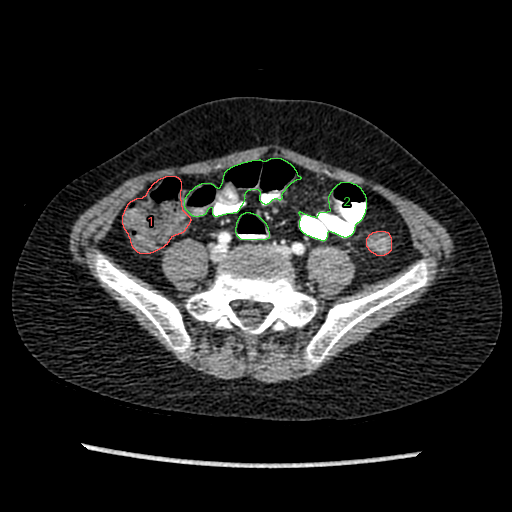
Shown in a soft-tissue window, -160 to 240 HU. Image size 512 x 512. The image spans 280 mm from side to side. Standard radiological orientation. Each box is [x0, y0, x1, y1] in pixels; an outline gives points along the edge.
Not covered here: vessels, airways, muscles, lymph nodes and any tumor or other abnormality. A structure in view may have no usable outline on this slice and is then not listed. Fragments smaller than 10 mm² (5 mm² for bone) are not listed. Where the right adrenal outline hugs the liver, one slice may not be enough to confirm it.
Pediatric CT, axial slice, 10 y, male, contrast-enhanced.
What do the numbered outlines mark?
1: large intestine
2: small intestine
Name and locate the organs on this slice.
| Label | Position |
|---|---|
| Small intestine | outline 270,158 281,158 287,161 301,177 285,189 280,200 275,198 264,204 259,200 260,192 257,189 251,189 245,193 244,201 237,212 214,216 210,207 205,214 193,216 185,209 184,199 195,186 211,183 218,188 224,172 230,167 242,162 259,159 265,161; outline 245,212 250,212 258,215 266,223 269,231 268,238 240,239 236,235 236,222 239,216; outline 340,182 356,184 361,188 366,197 365,213 362,219 355,225 353,233 347,237 343,237 329,231 326,239 323,241 303,233 299,227 300,216 298,212 300,211 316,217 319,212 329,211 328,196 332,189 |
| Large intestine | outline 165,176 176,176 180,179 182,209 191,220 183,232 172,236 163,247 150,253 139,253 131,245 122,224 122,215 130,201 144,196 154,182; outline 376,231 388,232 391,237 391,250 384,255 376,255 371,252 366,246 366,238 369,234 |
| Skeleton | outline 98,254 104,256 113,267 128,278 166,299 177,309 189,338 189,343 184,353 178,353 160,330 151,325 149,320 144,317 144,314 134,304 99,277 95,261; outline 223,274 228,274 234,281 243,278 252,281 267,278 273,283 282,278 286,279 293,291 315,300 314,316 302,325 290,325 276,318 263,330 257,332 274,305 268,301 255,299 252,295 228,302 239,324 234,323 227,316 229,327 218,326 218,318 213,321 194,318 187,307 188,301 196,294 210,291 218,277; outline 420,260 425,261 427,272 423,285 358,321 335,342 331,352 320,361 313,362 304,356 305,349 325,323 331,309 338,304 358,300 383,289 407,273 |
| Outer skin contour | outline 244,96 318,101 364,118 410,152 470,210 485,235 493,258 501,293 501,322 489,355 465,381 425,401 378,415 341,420 268,421 194,415 118,401 60,379 29,352 14,322 12,284 22,249 48,203 71,181 170,118 206,102 |